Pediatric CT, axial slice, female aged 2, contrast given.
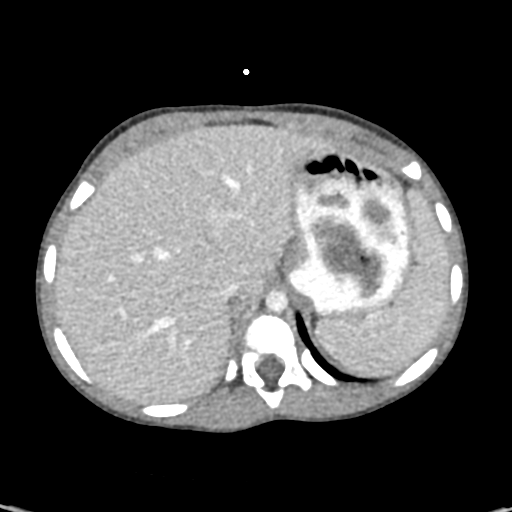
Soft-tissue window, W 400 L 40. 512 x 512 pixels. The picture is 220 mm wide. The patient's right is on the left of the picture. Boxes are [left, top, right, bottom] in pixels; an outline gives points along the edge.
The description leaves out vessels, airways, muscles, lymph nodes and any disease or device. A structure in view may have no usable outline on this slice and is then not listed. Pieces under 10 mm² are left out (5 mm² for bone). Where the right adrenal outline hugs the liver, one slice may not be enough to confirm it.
On this slice:
Liver at outline 220,125 299,130 317,136 325,146 306,154 294,168 293,222 289,243 261,292 235,302 229,351 213,388 199,397 173,403 146,404 125,399 104,389 87,373 58,324 54,284 62,237 102,177 122,158 170,134. Spinal canal: outline 270,355 276,358 284,367 275,385 270,385 267,383 257,372 257,369 261,362 267,356. Stomach: outline 325,149 348,152 391,173 401,185 409,215 412,254 405,282 389,303 358,315 319,317 285,280 286,270 298,246 294,190 296,171 304,159. The left lung is at [299, 322, 306, 339]. Spleen: outline 411,187 420,190 429,201 447,246 450,261 447,314 433,342 413,362 393,375 369,377 351,371 331,358 319,343 315,327 325,319 363,316 390,305 398,297 415,258 415,233 407,195. Bones: [44, 245, 56, 282]; outline 56,328 60,330 81,368 88,377 89,381 80,377 72,369 58,349 54,338 54,331; [70, 181, 94, 208]; [143, 404, 186, 417]; [226, 360, 236, 380]; outline 262,315 275,316 288,325 293,336 297,361 310,381 310,386 306,390 294,383 280,386 278,381 285,369 283,360 272,352 260,353 254,362 254,369 263,382 261,389 271,393 281,389 283,391 281,399 275,407 271,407 254,386 248,385 244,381 242,358 245,353 256,351 247,344 247,331 252,322; [301, 349, 335, 385]; outline 431,349 436,350 436,355 430,365 414,379 402,385 396,385 396,381 403,373; [402, 162, 421, 179]; [435, 203, 451, 231]; [451, 265, 462, 301]. The skin surface is at outline 274,103 318,104 355,114 397,136 431,169 459,221 468,265 465,314 451,350 432,375 408,394 374,411 347,419 274,421 238,431 203,432 143,425 108,413 83,396 62,375 46,348 38,322 35,296 37,258 44,230 58,200 95,145 134,115 170,106.